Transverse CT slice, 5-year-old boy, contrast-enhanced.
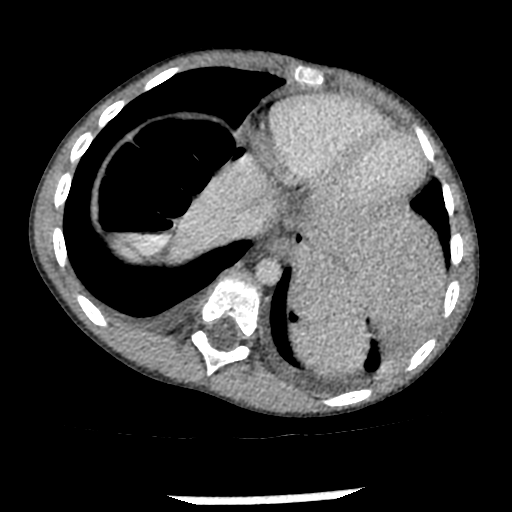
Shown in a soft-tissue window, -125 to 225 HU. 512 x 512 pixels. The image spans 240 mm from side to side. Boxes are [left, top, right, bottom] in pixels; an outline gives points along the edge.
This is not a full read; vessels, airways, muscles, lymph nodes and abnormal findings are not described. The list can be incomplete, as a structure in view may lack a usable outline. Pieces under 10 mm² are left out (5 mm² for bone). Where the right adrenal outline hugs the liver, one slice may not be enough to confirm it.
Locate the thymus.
At [266, 85, 315, 100].
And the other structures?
Spinal canal: [208, 318, 239, 348]
Left lung: outline 286,269 288,269 289,271 289,280 287,282 287,288 285,291 285,337 287,339 287,344 291,352 291,360 284,358 280,354 274,342 274,337 272,335 272,326 270,323 272,297; outline 433,180 436,180 441,187 443,206 447,213 449,237 447,240 448,252 446,256 438,232 432,224 411,205 412,201; 5.4 cm²
Heart: outline 318,91 341,92 361,98 398,120 418,141 426,161 423,180 418,189 393,211 356,224 315,221 285,193 249,147 246,128 260,108 284,96; 38.9 cm²
Esophagus: [266, 237, 290, 255]
Liver: outline 250,153 289,201 312,222 336,227 358,226 405,206 432,232 441,257 443,294 427,334 399,365 380,372 384,353 378,328 356,304 322,289 294,289 296,249 306,237 282,213 263,231 236,237 173,263 166,262 176,230 192,206 222,172; 47.0 cm²
Spleen: outline 306,290 335,295 354,305 361,313 367,333 367,350 360,367 353,373 345,376 325,375 307,367 296,355 291,342 291,328 300,321 301,316 292,302 297,294; 11.7 cm²
Large intestine: outline 169,116 202,116 222,122 243,138 246,152 203,189 157,254 131,263 117,255 98,230 95,219 98,182 109,157 132,132 147,122; 30.1 cm²
Bones: [53, 229, 65, 264]; [54, 174, 70, 204]; [70, 133, 91, 159]; [78, 297, 104, 325]; [99, 102, 122, 124]; [147, 68, 175, 87]; outline 197,332 203,333 208,343 215,350 220,352 228,352 240,346 243,346 247,349 247,354 241,359 224,363 210,372 208,371 208,366 204,355 193,341 193,336; [202, 280, 258, 334]; [294, 67, 321, 83]; [328, 390, 369, 405]; [410, 341, 433, 368]; [417, 130, 433, 159]; [444, 186, 453, 211]; [444, 283, 458, 313]; [450, 235, 463, 262]
Skin surface: outline 215,47 272,50 369,76 399,93 423,114 453,162 477,237 479,272 475,297 460,329 431,366 411,384 377,403 339,415 290,418 251,411 199,391 156,380 122,363 88,337 56,300 36,267 29,242 32,202 46,166 71,128 105,96 144,70 179,54